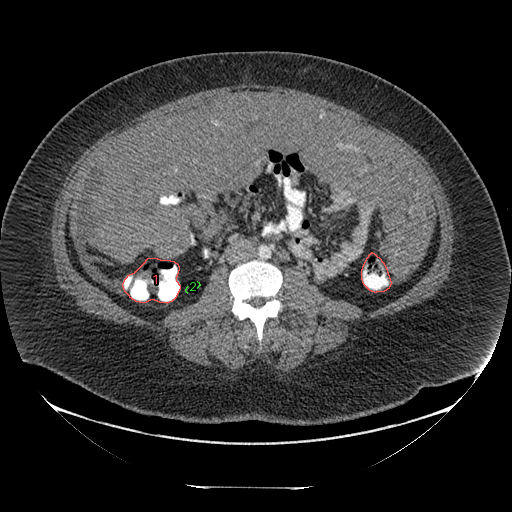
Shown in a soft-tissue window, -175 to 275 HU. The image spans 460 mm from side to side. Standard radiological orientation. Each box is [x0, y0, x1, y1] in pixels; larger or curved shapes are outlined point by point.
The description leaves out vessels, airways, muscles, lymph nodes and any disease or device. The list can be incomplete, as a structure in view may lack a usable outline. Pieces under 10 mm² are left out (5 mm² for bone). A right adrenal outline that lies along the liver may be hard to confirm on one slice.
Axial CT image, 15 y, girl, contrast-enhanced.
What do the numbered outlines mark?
1: large intestine
2: right kidney
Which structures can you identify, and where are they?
- Large intestine: [122, 258, 180, 303]; [361, 252, 391, 292]; 23.6 cm²
- Small intestine: [158, 190, 189, 206]; [189, 230, 199, 247]; outline 197,190 213,194 219,198 219,201 212,202 203,198 195,198 194,196; [201, 245, 217, 260]; [246, 181, 261, 195]; outline 269,146 284,153 296,151 302,159 306,172 300,176 298,186 306,192 305,210 312,230 322,238 322,243 315,250 318,257 327,260 345,240 350,240 353,228 359,221 357,203 340,208 329,216 323,213 322,208 331,203 333,186 345,188 362,200 375,202 361,256 346,271 323,283 316,283 310,263 295,258 283,239 269,240 259,235 265,220 278,220 286,212 276,178 265,171; 58.4 cm²
- Right kidney: [185, 281, 200, 293]
- Bones: outline 255,260 272,265 279,270 282,276 282,284 273,296 251,295 249,298 242,300 255,309 261,308 272,300 277,300 280,303 276,316 269,316 264,322 261,339 258,338 256,326 249,317 240,319 233,312 232,307 235,299 229,286 231,272 240,265
- Skin surface: outline 251,50 311,54 371,72 427,106 462,147 492,199 511,259 511,287 500,331 488,362 477,376 449,385 428,387 397,407 340,423 186,423 118,407 22,358 2,296 0,239 2,215 12,189 40,142 70,109 121,76 174,58